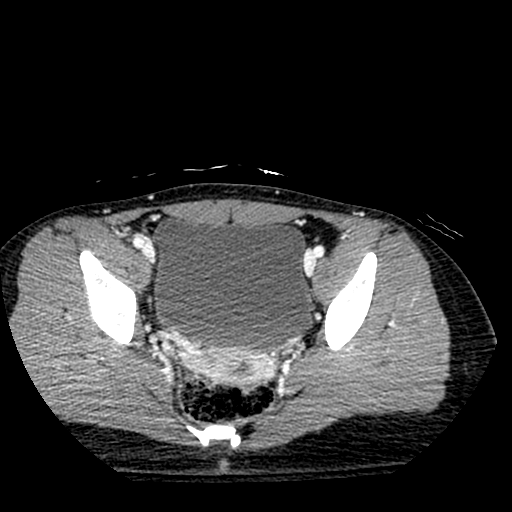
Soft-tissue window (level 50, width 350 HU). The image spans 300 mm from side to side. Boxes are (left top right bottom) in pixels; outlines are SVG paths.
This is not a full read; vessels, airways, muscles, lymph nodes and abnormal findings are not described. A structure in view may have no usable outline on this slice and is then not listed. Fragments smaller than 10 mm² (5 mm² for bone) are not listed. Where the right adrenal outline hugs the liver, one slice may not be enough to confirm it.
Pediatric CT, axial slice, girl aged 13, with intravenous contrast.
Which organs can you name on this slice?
Small bowel, bladder, rectum and uterus with cervix.
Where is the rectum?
Outline M183 373L194 374L214 382L239 385L266 381L274 389L273 406L263 416L240 422L195 424L184 415L177 399V382Z.
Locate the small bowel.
At (140 218 149 233).
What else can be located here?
- Bladder: outline M167 218L215 228L278 225L296 228L305 239L301 268L311 303L309 329L296 340L265 353H256L242 345L214 347L193 343L176 329L161 327L155 313L159 261L155 232L158 224Z
- Uterus with cervix: outline M179 339L209 348L242 347L257 355L267 354L276 360L275 376L271 380L261 379L246 384L212 380L201 373L185 368L181 364L180 352L176 345V341Z
- Bone: outline M84 250L91 252L104 269L132 290L135 295L134 331L126 344L118 343L101 329L92 318L79 262L80 254Z; outline M212 425L231 426L234 428L235 433L240 438L239 443L236 446H232L229 438H211L207 444L204 445L187 427L191 426L199 431H202Z; outline M369 252L375 254L377 265L368 311L353 336L339 349L333 350L325 338L324 329L327 310L333 299L353 277L364 256Z
- Body surface (skin): outline M193 183L278 186L376 208L418 228L457 263L491 321L495 346L467 400L429 444L389 473L362 477L255 483L137 481L105 463L66 428L40 394L16 346L1 289V246L26 225L61 208L116 201Z